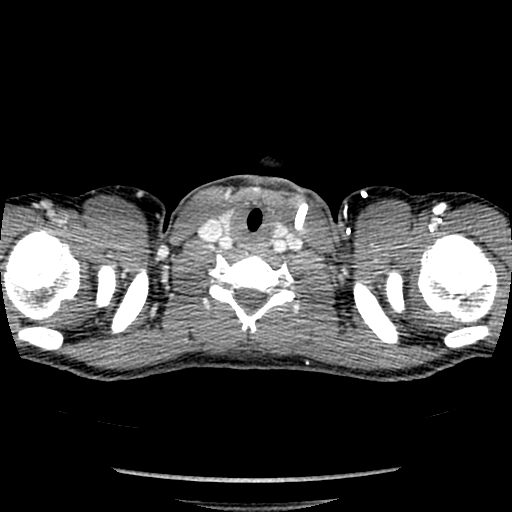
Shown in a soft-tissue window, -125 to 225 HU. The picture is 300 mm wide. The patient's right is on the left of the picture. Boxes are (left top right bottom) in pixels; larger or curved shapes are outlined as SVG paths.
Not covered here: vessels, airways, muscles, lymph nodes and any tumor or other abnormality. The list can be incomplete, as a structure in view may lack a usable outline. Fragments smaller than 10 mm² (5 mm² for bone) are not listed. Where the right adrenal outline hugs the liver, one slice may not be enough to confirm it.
Transverse CT slice, 12-year-old male, with intravenous and oral contrast.
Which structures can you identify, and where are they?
The spinal canal is at (235 288 268 310). Esophagus: (242 234 261 251). Skeleton at outline M38 231L46 232L67 246L79 265V286L74 295L63 299L50 315L34 319L19 310L10 299L4 275L15 246L29 234Z; (18 328 61 349); (97 266 115 305); outline M141 273H143L147 279V294L145 301L135 318L123 330L115 331L112 327L114 317L124 299L128 288L136 277Z; outline M213 285H219L224 289L231 290L234 301L247 316H252L262 308L273 295L282 290H287L291 292L293 294V297L290 300L285 301L279 305H274L265 311L255 321V329L252 330L248 327L243 328L242 323L235 310L227 302L221 301L212 296L210 288Z; outline M219 255L229 265H233L240 260L251 256L259 257L273 270H278L284 265L291 277V280L289 281L282 275L274 285L266 290L244 286L234 287L228 282L211 274L212 270L216 266V258Z; outline M358 284L364 286L375 298L384 315L392 324L396 332V337L393 342L389 343L380 339L365 322L356 306L354 298V291Z; (386 272 403 310); outline M451 235L468 239L479 249L495 272L496 287L491 305L483 315L472 321L458 319L448 311H435L424 299L418 285L422 257L438 239Z; (445 326 487 346). Outer skin contour at outline M242 174L289 180L311 190L331 205L362 188L389 186L419 194L466 192L498 206L510 217L511 282L510 300L492 349L481 357L433 375L397 382L289 369L213 367L181 369L138 379L100 381L37 363L21 353L1 300V212L9 201L35 192L79 194L103 186L124 185L144 190L170 206L205 183Z.